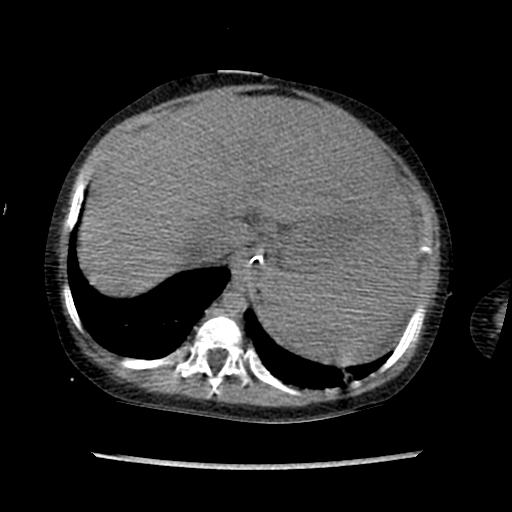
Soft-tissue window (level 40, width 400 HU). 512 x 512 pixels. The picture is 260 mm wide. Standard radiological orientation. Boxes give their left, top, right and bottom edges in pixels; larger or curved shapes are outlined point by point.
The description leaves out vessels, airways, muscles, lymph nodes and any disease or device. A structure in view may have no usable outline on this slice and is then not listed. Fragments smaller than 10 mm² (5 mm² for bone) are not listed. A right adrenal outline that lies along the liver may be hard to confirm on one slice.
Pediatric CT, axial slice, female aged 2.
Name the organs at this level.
Right lung, liver, spinal canal, esophagus, left lung, spleen and stomach.
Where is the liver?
Outline (219, 92) (272, 95) (310, 102) (368, 134) (397, 170) (415, 218) (416, 245) (407, 230) (392, 220) (369, 225) (364, 215) (301, 217) (292, 220) (280, 237) (271, 264) (264, 247) (243, 244) (230, 251) (220, 265) (183, 269) (136, 296) (115, 297) (97, 290) (86, 276) (76, 252) (78, 230) (93, 177) (130, 136) (189, 100).
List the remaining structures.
- Right lung: outline (72, 244) (77, 266) (87, 283) (101, 295) (114, 300) (137, 298) (176, 274) (189, 270) (225, 268) (229, 277) (221, 292) (172, 351) (151, 359) (130, 357) (104, 347) (85, 327) (68, 279) (68, 253)
- Spinal canal: left=204, top=348, right=229, bottom=370
- Esophagus: left=228, top=246, right=267, bottom=275
- Left lung: outline (249, 309) (253, 311) (264, 330) (277, 344) (309, 360) (338, 368) (363, 364) (379, 358) (384, 358) (384, 361) (365, 377) (350, 379) (343, 387) (309, 389) (287, 384) (265, 367) (250, 341) (245, 330) (244, 319)
- Spleen: outline (388, 222) (405, 233) (414, 258) (410, 304) (394, 337) (377, 353) (350, 364) (317, 360) (288, 345) (266, 315) (258, 292) (258, 279) (272, 267) (282, 272) (325, 274) (353, 249) (368, 228)
- Stomach: outline (322, 217) (363, 218) (364, 228) (348, 250) (324, 271) (312, 273) (279, 269) (278, 248) (294, 223)
- Bones: left=65, top=290, right=78, bottom=326; left=67, top=184, right=83, bottom=227; left=124, top=360, right=164, bottom=369; outline (220, 316) (231, 320) (237, 327) (239, 336) (233, 345) (241, 351) (238, 355) (241, 358) (240, 362) (250, 380) (243, 383) (237, 373) (224, 373) (220, 377) (221, 379) (215, 387) (215, 391) (210, 380) (217, 378) (225, 365) (230, 355) (227, 348) (219, 345) (209, 347) (203, 354) (202, 357) (205, 359) (209, 368) (210, 375) (205, 371) (198, 370) (184, 376) (180, 369) (176, 370) (179, 364) (186, 362) (190, 358) (192, 354) (191, 349) (202, 337) (198, 333) (203, 325) (209, 320); outline (249, 350) (255, 354) (260, 365) (273, 378) (295, 393) (291, 393) (280, 389) (259, 378) (251, 367) (250, 358) (248, 356) (245, 357); outline (420, 310) (421, 311) (419, 312) (421, 314) (421, 319) (420, 323) (418, 324) (419, 327) (414, 332) (413, 339) (408, 344) (408, 346) (401, 355) (393, 363) (385, 367) (386, 363) (394, 353) (404, 335) (410, 321) (414, 315); left=423, top=247, right=428, bottom=251
- Skin surface: outline (219, 70) (253, 71) (311, 84) (366, 104) (404, 135) (437, 192) (452, 246) (449, 299) (423, 363) (397, 394) (379, 405) (336, 417) (294, 423) (235, 421) (142, 407) (120, 401) (96, 386) (74, 366) (64, 351) (48, 302) (44, 257) (52, 213) (73, 162) (105, 121) (139, 97) (166, 82); left=470, top=289, right=509, bottom=348